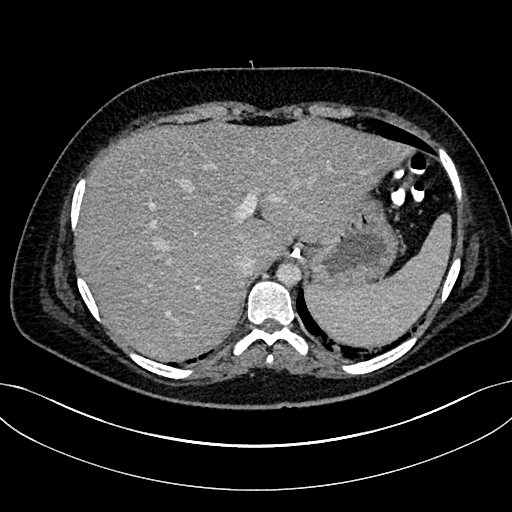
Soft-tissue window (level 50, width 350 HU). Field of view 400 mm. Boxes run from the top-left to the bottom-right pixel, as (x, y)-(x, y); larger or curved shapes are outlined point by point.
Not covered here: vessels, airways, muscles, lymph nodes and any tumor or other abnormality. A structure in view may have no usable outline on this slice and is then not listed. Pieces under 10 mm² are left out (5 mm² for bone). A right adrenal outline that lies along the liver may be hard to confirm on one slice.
Axial CT image, male aged 15, with contrast.
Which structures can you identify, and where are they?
- Liver: outline (305, 116) (410, 146) (414, 152) (352, 203) (313, 241) (294, 240) (280, 257) (261, 271) (246, 287) (233, 327) (213, 348) (189, 359) (167, 362) (144, 355) (121, 339) (107, 322) (88, 287) (80, 260) (82, 203) (97, 160) (123, 139) (161, 125) (218, 122) (277, 127)
- Spinal canal: (260, 319)-(278, 332)
- Esophagus: (285, 243)-(306, 262)
- Left lung: outline (300, 295) (303, 298) (305, 307) (311, 319) (316, 325) (317, 330) (309, 329) (304, 324) (298, 312) (296, 301); outline (376, 122) (384, 122) (400, 130) (403, 130) (418, 138) (427, 145) (428, 148) (422, 149) (415, 145) (405, 143) (403, 141) (398, 141) (395, 139) (391, 139) (389, 137) (385, 137) (376, 129) (374, 124)
- Spleen: outline (445, 213) (451, 217) (445, 267) (431, 301) (412, 325) (399, 337) (372, 347) (344, 343) (330, 335) (312, 312) (307, 287) (312, 284) (357, 287) (387, 279) (420, 252) (437, 218)
- Stomach: outline (366, 196) (372, 196) (379, 204) (395, 236) (398, 250) (393, 263) (383, 275) (369, 283) (334, 286) (315, 282) (310, 265) (317, 239)
- Large intestine: (390, 153)-(428, 205)
- Bones: outline (81, 180) (84, 181) (84, 192) (80, 203) (77, 221) (75, 226) (73, 227) (71, 217) (72, 199) (76, 186); outline (79, 278) (85, 282) (94, 300) (99, 318) (98, 320) (90, 311) (80, 293) (78, 288); outline (132, 354) (180, 370) (189, 370) (190, 373) (184, 377) (179, 378) (161, 375) (150, 371) (138, 364) (131, 357); outline (285, 327) (304, 341) (307, 346) (307, 350) (304, 354) (300, 353) (287, 340) (283, 338) (278, 338) (273, 343) (268, 344) (261, 337) (258, 337) (252, 341) (239, 354) (234, 353) (236, 345) (254, 329) (261, 330) (268, 334) (272, 334) (276, 331) (280, 331); (248, 282)-(293, 324); (267, 355)-(273, 361); outline (414, 338) (415, 340) (413, 344) (407, 351) (396, 359) (381, 367) (365, 373) (350, 373) (344, 369) (344, 366) (350, 366) (370, 360) (389, 352) (403, 343); outline (440, 150) (442, 150) (448, 156) (455, 168) (460, 188) (459, 197) (456, 193) (452, 180) (442, 163) (440, 158); outline (456, 260) (459, 260) (459, 271) (449, 293) (443, 300) (442, 292) (444, 284) (450, 268)
- Skin surface: outline (245, 66) (327, 66) (367, 70) (414, 87) (445, 110) (479, 154) (510, 214) (510, 324) (492, 337) (372, 393) (325, 405) (260, 411) (195, 407) (156, 399) (89, 373) (27, 339) (18, 329) (10, 305) (14, 260) (34, 201) (74, 135) (102, 106) (139, 82) (182, 70)